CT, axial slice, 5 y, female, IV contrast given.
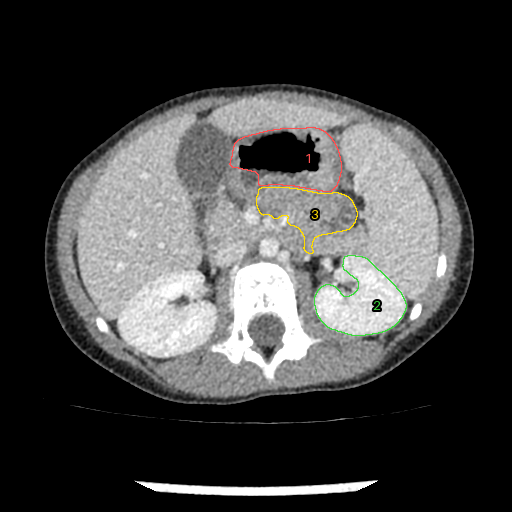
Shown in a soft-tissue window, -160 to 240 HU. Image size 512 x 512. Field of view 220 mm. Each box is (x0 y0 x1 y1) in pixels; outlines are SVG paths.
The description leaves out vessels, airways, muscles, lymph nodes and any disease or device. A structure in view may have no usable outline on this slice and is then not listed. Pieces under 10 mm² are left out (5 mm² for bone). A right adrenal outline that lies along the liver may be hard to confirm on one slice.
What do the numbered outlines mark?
1: stomach
2: left kidney
3: small intestine
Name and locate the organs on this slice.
- Spinal canal: (250 315 283 346)
- Liver: outline M185 114H195L196 117L177 140L173 172L191 206L192 236L201 255L200 261L192 268L158 273L124 302L113 319H107L87 291L78 262V229L86 201L103 171L122 149L156 126Z; outline M245 98H265L319 108L341 114L348 118L349 122L335 126H280L241 135H231L209 118L218 108Z
- Gallbladder: outline M199 121L213 124L226 135L229 141V156L219 183L213 191L205 193L187 188L175 169L176 153L182 134L187 128Z
- Spleen: outline M354 124L370 126L393 141L416 168L433 202L437 219V262L428 287L415 298L402 291L378 266L372 254L366 197L354 173L344 165L340 149L342 133Z
- Stomach: outline M306 127L325 131L338 149L341 172L337 185L331 191L281 184L259 185L258 175L254 171L229 164L234 143L244 136L273 129Z
- Pancreas: (208 207 253 248); (314 230 369 254)
- Duodenum: outline M213 193L219 194L220 202L217 206L213 207L207 213L206 216L208 250L207 252H205L199 246L194 232L196 216L192 204V198L196 196H205Z; (227 169 257 203); (281 227 302 250)
- Small intestine: outline M261 187H289L318 193L344 194L352 200L356 208L355 222L349 229L315 237L311 246L313 252L308 253L303 248L302 233L297 227L287 222L286 215L273 218L259 212L256 196Z
- Right kidney: outline M177 271H198L203 274L204 282L195 289L173 297L166 304L177 308L201 301L211 302L216 311L215 329L205 343L185 353L170 357L146 354L125 340L117 327L118 317L125 304L140 289L163 274Z
- Left kidney: outline M347 255L367 258L401 292L406 308L402 317L391 328L378 333L351 335L327 327L318 317L314 296L321 286L333 285L344 296L352 294L358 287L357 280L343 269V258Z
- Skeleton: (97 319 106 330); outline M261 262L279 266L289 277L301 327L312 340L301 357L281 361L270 377L253 361L241 359L233 362L214 349L231 335L235 274L246 266Z with a hole M267 311L277 314L285 326L283 345L268 363L251 349L252 341L247 331L249 320L256 313Z; (411 305 420 317); (437 256 445 275)
- Outer skin contour: outline M266 83L310 86L358 100L406 120L436 146L461 188L471 219L473 262L466 292L448 322L430 340L387 373L362 385L269 396L228 405L185 404L157 397L96 363L76 346L62 327L50 298L45 270V238L52 206L75 166L140 114L197 90Z